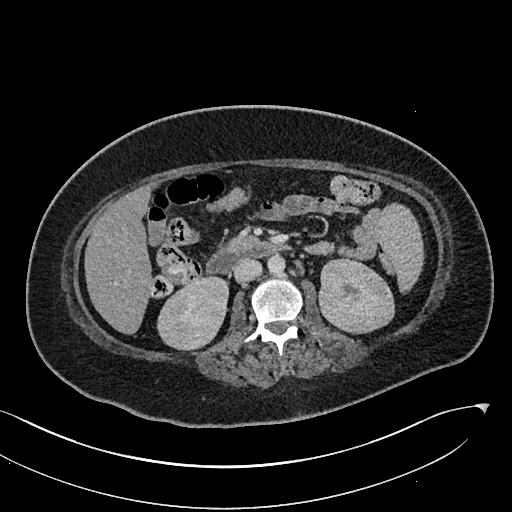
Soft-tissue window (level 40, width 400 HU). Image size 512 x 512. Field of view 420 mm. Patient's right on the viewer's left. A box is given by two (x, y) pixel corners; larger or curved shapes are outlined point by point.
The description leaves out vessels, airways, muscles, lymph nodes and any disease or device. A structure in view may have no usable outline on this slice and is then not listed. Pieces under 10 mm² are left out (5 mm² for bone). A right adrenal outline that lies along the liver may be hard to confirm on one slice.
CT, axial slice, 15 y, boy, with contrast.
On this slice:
| Organ or tissue | Where |
|---|---|
| Spinal canal | outline (281, 320) (289, 323) (287, 329) (283, 333) (275, 334) (268, 329) (268, 324) |
| Liver | outline (157, 182) (159, 185) (150, 191) (142, 216) (150, 265) (149, 293) (137, 329) (127, 335) (110, 324) (94, 307) (86, 284) (85, 253) (94, 226) (113, 204) (140, 186); about 49.0 cm² on this slice |
| Spleen | outline (392, 202) (399, 202) (410, 211) (418, 226) (423, 245) (421, 271) (410, 290) (405, 293) (398, 287) (396, 267) (379, 238) (379, 227) (385, 208); about 18.3 cm² on this slice |
| Pancreas | outline (239, 235) (252, 235) (259, 238) (260, 241) (249, 248) (242, 250) (230, 250) (223, 247) (223, 245) (228, 240); about 2.9 cm² on this slice |
| Duodenum | outline (262, 242) (270, 244) (286, 244) (292, 247) (293, 249) (277, 251) (260, 258) (244, 257) (236, 263) (228, 274) (209, 274) (206, 272) (206, 264) (209, 258) (219, 249) (222, 248) (228, 251) (240, 252) (248, 250); about 8.1 cm² on this slice |
| Small intestine | outline (202, 172) (218, 175) (225, 184) (225, 191) (218, 197) (206, 201) (180, 206) (171, 205) (167, 211) (166, 226) (161, 240) (157, 246) (151, 245) (147, 237) (147, 212) (152, 203) (153, 195) (162, 192) (174, 178) (194, 176); outline (293, 193) (328, 197) (340, 206) (355, 207) (364, 213) (371, 208) (382, 207) (383, 212) (377, 229) (380, 244) (373, 258) (360, 261) (338, 254) (312, 254) (303, 249) (304, 245) (320, 240) (355, 248) (357, 244) (348, 233) (353, 226) (362, 221) (357, 213) (337, 212) (329, 216) (320, 212) (311, 212) (280, 221) (264, 220) (255, 215) (263, 199) (270, 198) (281, 202) (285, 196); about 41.1 cm² on this slice |
| Large intestine | outline (174, 216) (182, 217) (200, 234) (199, 239) (195, 243) (179, 245) (178, 247) (200, 264) (202, 275) (185, 285) (176, 285) (168, 295) (153, 297) (150, 295) (152, 278) (160, 271) (156, 262) (156, 255) (168, 222); outline (245, 183) (249, 184) (252, 190) (251, 198) (247, 203) (239, 206) (235, 210) (228, 213) (213, 212) (207, 210) (204, 207) (208, 202) (227, 194) (237, 186); outline (338, 175) (345, 176) (349, 179) (359, 178) (375, 182) (381, 188) (381, 195) (375, 201) (368, 203) (364, 206) (342, 205) (332, 197) (329, 189) (329, 184) (331, 180); outline (380, 247) (385, 251) (393, 263) (395, 268) (395, 275) (388, 274) (382, 267) (377, 254) (377, 251); about 33.6 cm² on this slice |
| Right kidney | outline (208, 276) (220, 277) (228, 285) (225, 315) (217, 333) (207, 344) (198, 349) (178, 349) (166, 344) (161, 339) (157, 328) (158, 317) (164, 303) (179, 289); about 26.6 cm² on this slice |
| Left kidney | outline (338, 258) (348, 258) (364, 264) (387, 283) (394, 303) (394, 316) (388, 323) (364, 333) (352, 333) (336, 327) (324, 317) (318, 301) (320, 275) (327, 262); about 30.5 cm² on this slice |
| Skeleton | outline (274, 280) (288, 282) (298, 291) (301, 298) (301, 306) (293, 319) (276, 319) (266, 322) (263, 325) (267, 330) (276, 335) (283, 334) (292, 326) (297, 329) (297, 336) (288, 338) (283, 343) (281, 354) (273, 341) (263, 341) (259, 333) (253, 339) (246, 340) (258, 327) (258, 319) (252, 305) (252, 296) (258, 287) |
| Outer skin contour | outline (244, 104) (308, 108) (372, 124) (419, 146) (455, 176) (479, 214) (493, 266) (491, 315) (483, 338) (468, 357) (322, 415) (286, 423) (246, 424) (227, 429) (196, 429) (139, 417) (83, 395) (46, 365) (28, 328) (26, 277) (36, 232) (63, 184) (95, 153) (140, 126) (190, 110) |